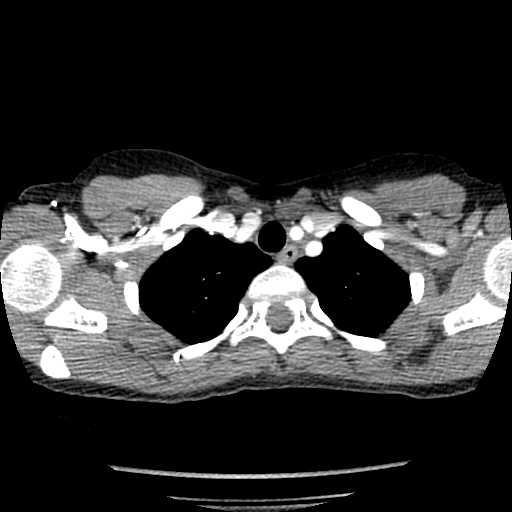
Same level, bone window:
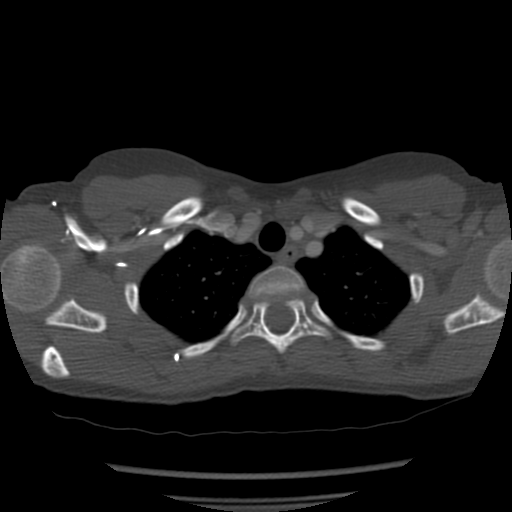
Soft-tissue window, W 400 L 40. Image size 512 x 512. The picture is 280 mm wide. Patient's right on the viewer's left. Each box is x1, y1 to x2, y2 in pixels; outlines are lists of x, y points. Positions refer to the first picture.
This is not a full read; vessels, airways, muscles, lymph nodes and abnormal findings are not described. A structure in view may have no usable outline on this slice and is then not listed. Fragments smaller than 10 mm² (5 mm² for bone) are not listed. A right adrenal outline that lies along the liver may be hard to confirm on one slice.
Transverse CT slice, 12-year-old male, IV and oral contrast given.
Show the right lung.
Outline [193, 230, 219, 236, 233, 244, 253, 244, 271, 262, 251, 278, 237, 303, 235, 314, 217, 334, 190, 342, 155, 321, 143, 309, 140, 284, 147, 271].
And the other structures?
Spinal canal: x1=268 y1=306 x2=291 y2=328
Esophagus: x1=276 y1=246 x2=298 y2=262
Left lung: outline [342, 226, 351, 228, 366, 244, 394, 264, 406, 275, 409, 284, 407, 303, 383, 329, 371, 335, 339, 327, 320, 306, 318, 296, 296, 268, 301, 258, 317, 258, 324, 250, 324, 239]
Skeleton: outline [33, 244, 45, 248, 57, 260, 60, 265, 61, 279, 57, 294, 51, 302, 39, 309, 24, 311, 6, 302, 1, 261, 23, 245]; x1=40 y1=345 x2=69 y2=377; outline [71, 297, 83, 308, 101, 312, 106, 317, 106, 328, 100, 333, 91, 333, 72, 327, 46, 324, 45, 318, 65, 300, 68, 300]; x1=124 y1=282 x2=138 y2=314; outline [192, 195, 200, 198, 202, 205, 191, 218, 188, 219, 185, 223, 182, 223, 177, 226, 175, 229, 166, 224, 159, 224, 161, 217, 168, 209, 185, 197]; x1=165 y1=231 x2=183 y2=249; outline [279, 265, 295, 272, 304, 287, 299, 292, 270, 295, 264, 316, 265, 324, 275, 334, 285, 333, 294, 322, 294, 314, 285, 302, 292, 297, 299, 298, 305, 304, 306, 314, 329, 332, 328, 337, 317, 335, 299, 337, 281, 353, 262, 337, 253, 335, 246, 336, 234, 344, 231, 341, 234, 332, 232, 330, 203, 354, 191, 358, 183, 356, 180, 350, 208, 342, 221, 335, 238, 313, 240, 304, 243, 304, 247, 311, 239, 324, 243, 325, 253, 313, 254, 303, 262, 300, 261, 297, 251, 297, 248, 294, 253, 281, 262, 273]; x1=311 y1=299 x2=332 y2=326; outline [341, 332, 355, 336, 374, 338, 380, 340, 384, 343, 384, 347, 375, 352, 356, 348, 346, 337, 340, 333]; x1=342 y1=197 x2=380 y2=225; x1=364 y1=233 x2=383 y2=249; x1=409 y1=272 x2=424 y2=303; outline [477, 293, 479, 293, 492, 305, 502, 308, 504, 310, 502, 316, 491, 323, 469, 327, 457, 331, 453, 334, 448, 334, 443, 323, 444, 317, 450, 312, 468, 303]; x1=484 y1=238 x2=511 y2=300
Outer skin contour: outline [132, 148, 174, 152, 212, 168, 264, 183, 295, 180, 388, 154, 427, 153, 451, 160, 473, 176, 497, 187, 510, 211, 510, 302, 489, 360, 475, 385, 462, 395, 434, 399, 288, 388, 242, 391, 182, 403, 149, 403, 69, 395, 38, 383, 20, 355, 1, 302, 1, 213, 19, 194, 32, 186, 67, 180, 103, 154]